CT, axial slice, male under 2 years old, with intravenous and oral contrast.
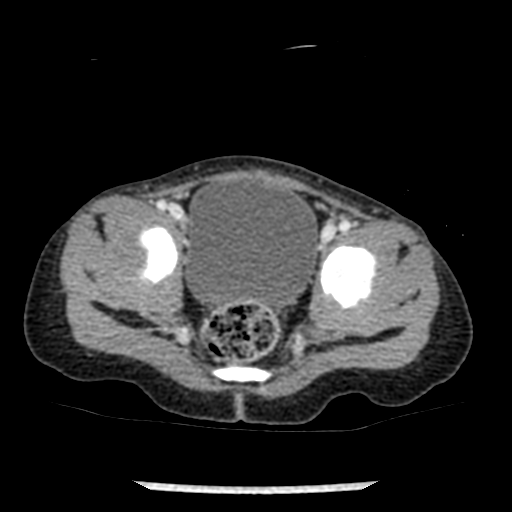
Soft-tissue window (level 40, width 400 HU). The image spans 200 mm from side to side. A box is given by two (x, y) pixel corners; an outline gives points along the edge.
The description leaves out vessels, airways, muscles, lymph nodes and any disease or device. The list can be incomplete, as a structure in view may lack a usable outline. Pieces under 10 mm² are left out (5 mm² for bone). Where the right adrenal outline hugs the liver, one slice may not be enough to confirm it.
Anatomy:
Urinary bladder: outline (234, 178) (279, 184) (299, 196) (315, 216) (318, 237) (313, 269) (305, 286) (285, 305) (275, 306) (255, 299) (207, 302) (196, 298) (188, 286) (192, 199) (202, 187)
Rectum: outline (235, 302) (256, 302) (267, 306) (275, 314) (279, 325) (279, 334) (272, 348) (264, 356) (248, 363) (231, 363) (215, 358) (206, 350) (200, 338) (200, 330) (207, 316) (217, 308)
Bones: (140, 227)-(177, 282); (214, 367)-(269, 381); outline (340, 246) (363, 248) (373, 256) (375, 261) (369, 293) (365, 298) (360, 298) (354, 305) (348, 307) (343, 307) (330, 293) (325, 293) (321, 283) (321, 271) (324, 262)
Skin surface: outline (228, 155) (261, 156) (302, 166) (366, 194) (414, 222) (453, 272) (467, 304) (471, 341) (457, 370) (434, 389) (404, 405) (386, 406) (347, 397) (304, 423) (255, 425) (175, 415) (130, 385) (75, 379) (43, 363) (26, 339) (24, 309) (34, 269) (55, 231) (86, 202) (105, 190) (199, 160)